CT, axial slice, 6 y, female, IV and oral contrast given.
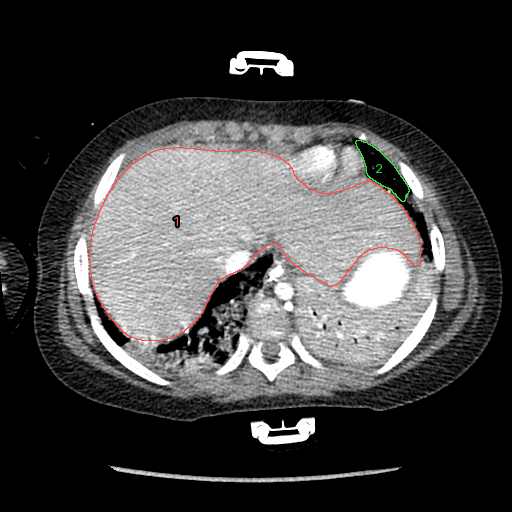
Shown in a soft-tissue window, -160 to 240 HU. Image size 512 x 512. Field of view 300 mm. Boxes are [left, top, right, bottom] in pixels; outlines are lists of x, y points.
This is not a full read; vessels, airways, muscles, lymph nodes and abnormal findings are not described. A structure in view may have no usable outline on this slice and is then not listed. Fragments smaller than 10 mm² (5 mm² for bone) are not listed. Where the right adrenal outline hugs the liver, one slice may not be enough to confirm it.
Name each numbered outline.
1: liver
2: left lung
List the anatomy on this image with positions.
[{"structure": "spinal canal", "location": ["[261, 340, 279, 355]"]},
{"structure": "right lung", "location": ["[103, 319, 125, 344]", "[161, 338, 185, 351]", "outline 231,278 235,279 238,292 235,296 225,303 222,303 211,310 211,316 213,320 211,329 215,332 215,334 212,334 211,329 207,326 199,327 196,329 196,325 205,312 215,290 221,284"]},
{"structure": "left lung", "location": ["outline 356,140 361,140 372,145 394,165 409,189 404,201 401,201 389,188 381,185 367,175 363,158 355,143"]},
{"structure": "heart", "location": ["[297, 143, 364, 186]"]},
{"structure": "esophagus", "location": ["[264, 260, 285, 285]"]},
{"structure": "liver", "location": ["outline 174,147 253,150 273,154 288,163 301,182 318,192 335,192 371,181 390,194 412,222 420,242 420,263 413,265 395,249 370,249 357,259 339,283 330,286 294,265 273,243 259,251 243,268 222,278 200,315 181,333 162,340 131,337 108,315 94,290 89,261 92,230 98,212 119,176 144,155"]},
{"structure": "stomach", "location": ["outline 376,251 389,251 399,254 408,264 411,276 403,292 393,301 379,307 360,307 343,298 340,285 351,277 358,264 365,257"]},
{"structure": "bones", "location": ["[73, 238, 88, 292]", "outline 92,321 96,321 108,336 125,352 132,361 145,367 164,380 166,383 162,384 151,381 126,367 102,343 94,331", "outline 119,156 122,156 122,158 115,178 105,195 97,203 94,199 97,187 107,169 112,162", "outline 241,336 244,336 249,340 248,346 243,356 233,369 224,373 219,373 219,370 230,360 237,351", "outline 260,342 262,344 260,350 261,357 266,364 274,364 280,359 279,353 281,350 281,345 293,354 293,362 286,366 271,380 261,370 253,366 249,360 250,354", "outline 294,336 297,336 303,348 318,363 319,366 315,366 308,363 300,356 292,345", "outline 432,299 435,301 435,311 433,318 421,339 400,361 389,369 379,372 379,370 387,363 404,342 404,340 413,331 414,327 418,323 422,315 431,305", "outline 402,164 407,166 411,170 420,183 422,189 422,195 420,197 413,192 404,178 401,169", "[430, 227, 445, 269]"]},
{"structure": "skin surface", "location": ["[1, 236, 28, 319]", "outline 190,96 250,100 356,100 402,118 433,140 458,167 477,197 493,234 501,265 499,317 486,347 474,363 439,391 394,409 328,407 301,414 249,410 245,414 230,413 193,421 171,421 103,405 83,397 61,382 42,357 34,333 36,259 39,253 36,235 46,203 72,160 107,125 140,106"]}]